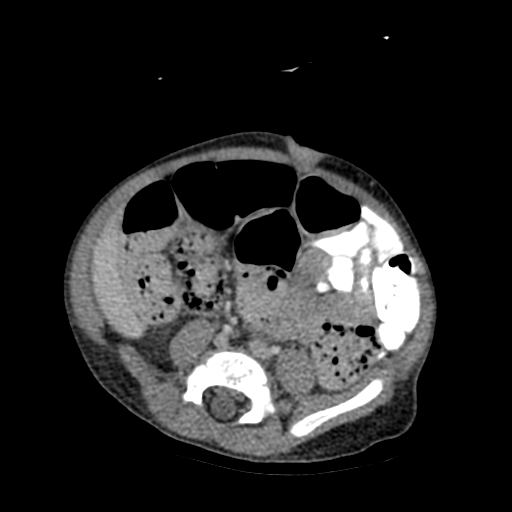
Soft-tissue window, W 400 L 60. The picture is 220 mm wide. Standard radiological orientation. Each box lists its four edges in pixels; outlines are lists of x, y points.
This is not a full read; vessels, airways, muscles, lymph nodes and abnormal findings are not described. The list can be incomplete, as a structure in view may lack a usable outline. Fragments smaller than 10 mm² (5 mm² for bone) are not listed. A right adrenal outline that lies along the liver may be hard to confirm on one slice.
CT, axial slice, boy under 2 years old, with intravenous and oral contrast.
Anatomy:
Liver at outline (117, 209) (119, 209) (121, 216) (117, 232) (116, 261) (121, 285) (128, 302) (145, 325) (144, 333) (136, 338) (125, 337) (112, 327) (96, 299) (92, 286) (91, 264) (94, 251) (106, 223). The small intestine is at outline (364, 206) (397, 233) (415, 267) (419, 314) (403, 346) (391, 351) (381, 337) (376, 308) (370, 304) (362, 308) (354, 303) (350, 304) (349, 319) (321, 319) (312, 326) (307, 344) (296, 339) (276, 343) (268, 330) (291, 291) (306, 238) (326, 237) (354, 227) (362, 218). Large intestine at outline (232, 158) (282, 162) (298, 174) (315, 175) (359, 201) (359, 220) (328, 235) (304, 235) (289, 291) (265, 331) (246, 325) (237, 310) (234, 238) (231, 235) (222, 250) (227, 279) (221, 309) (208, 317) (193, 312) (169, 323) (148, 324) (129, 300) (120, 272) (118, 239) (124, 208) (142, 186) (169, 176) (184, 164); outline (353, 305) (362, 310) (373, 306) (378, 321) (379, 337) (387, 349) (375, 357) (370, 367) (352, 385) (336, 391) (323, 391) (319, 388) (316, 369) (308, 353) (312, 328) (323, 321) (350, 321). The right kidney is at left=157, top=327, right=171, bottom=340. Bones at outline (220, 352) (242, 353) (254, 360) (262, 369) (266, 378) (264, 385) (269, 391) (269, 400) (273, 411) (265, 411) (258, 422) (240, 422) (240, 418) (252, 408) (252, 400) (242, 391) (226, 385) (215, 384) (206, 387) (201, 393) (199, 404) (184, 399) (189, 376) (198, 366) (205, 365) (209, 358); outline (374, 380) (381, 381) (381, 389) (374, 397) (367, 402) (328, 418) (306, 434) (298, 436) (292, 433) (291, 430) (293, 426) (305, 417) (336, 406) (351, 399). Skin surface: outline (248, 133) (286, 136) (301, 146) (352, 166) (377, 183) (405, 220) (429, 271) (435, 299) (435, 321) (431, 342) (417, 376) (415, 417) (403, 433) (386, 437) (348, 455) (318, 461) (252, 461) (232, 457) (162, 432) (111, 394) (86, 362) (68, 319) (64, 284) (72, 245) (92, 211) (122, 181) (158, 160) (210, 140).